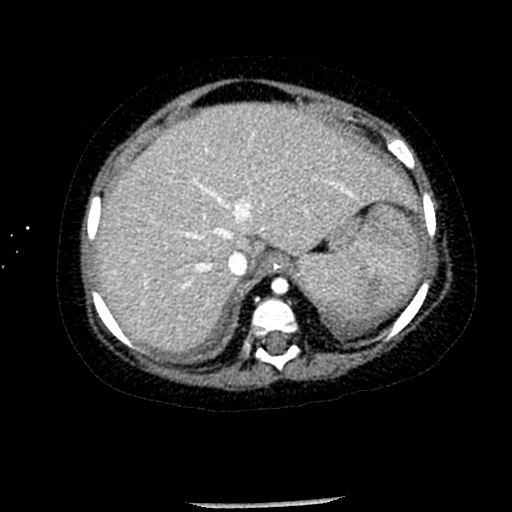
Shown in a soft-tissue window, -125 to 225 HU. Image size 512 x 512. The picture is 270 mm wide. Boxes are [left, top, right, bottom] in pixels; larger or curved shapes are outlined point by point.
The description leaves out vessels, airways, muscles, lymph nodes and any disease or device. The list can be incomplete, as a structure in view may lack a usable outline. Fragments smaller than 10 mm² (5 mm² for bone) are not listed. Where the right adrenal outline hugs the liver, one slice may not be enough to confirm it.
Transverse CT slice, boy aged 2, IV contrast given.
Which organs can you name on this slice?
Vertebral canal, esophagus, liver, spleen and stomach.
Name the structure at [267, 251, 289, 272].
Esophagus.
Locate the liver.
Outline 248,102 288,107 367,151 401,178 413,195 417,209 392,200 370,201 297,256 269,244 257,256 235,247 228,252 224,263 227,271 239,282 201,343 178,351 165,351 138,343 124,331 100,286 97,240 106,198 127,168 170,128 214,106; area 122.5 cm².
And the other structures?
- Vertebral canal: [264, 331, 287, 352]
- Spleen: outline 376,204 387,204 400,210 415,231 419,264 414,281 403,299 380,315 355,322 332,319 319,308 306,289 297,264 305,256 334,254 348,245; area 25.6 cm²
- Stomach: outline 358,212 361,214 363,220 354,238 341,248 330,253 326,245 326,236 333,229; area 2.3 cm²
- Bone: [88, 197, 100, 238]; outline 94,293 96,293 101,298 122,334 130,344 125,343 117,337 104,323 98,313 94,302; [253, 300, 295, 331]; outline 294,345 298,350 293,357 288,359 282,365 281,368 279,368 273,363 264,361 256,356 256,352 259,348 261,348 269,356 282,356; outline 395,140 401,141 411,154 413,160 412,166 407,165 389,149 388,145; outline 424,284 427,285 426,292 417,311 400,330 393,335 390,335 396,322; [423, 195, 435, 234]
- Body surface (skin): outline 239,55 296,58 366,80 399,100 437,144 455,180 469,222 477,285 473,311 465,329 445,355 425,372 394,385 330,401 279,409 218,412 179,407 122,393 101,381 74,349 58,306 56,260 64,201 84,148 110,113 151,81 191,62